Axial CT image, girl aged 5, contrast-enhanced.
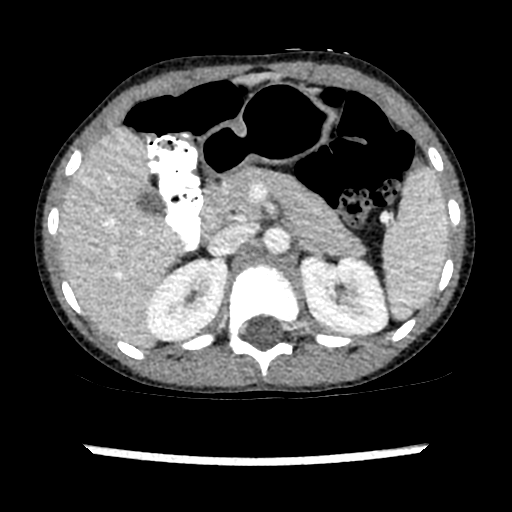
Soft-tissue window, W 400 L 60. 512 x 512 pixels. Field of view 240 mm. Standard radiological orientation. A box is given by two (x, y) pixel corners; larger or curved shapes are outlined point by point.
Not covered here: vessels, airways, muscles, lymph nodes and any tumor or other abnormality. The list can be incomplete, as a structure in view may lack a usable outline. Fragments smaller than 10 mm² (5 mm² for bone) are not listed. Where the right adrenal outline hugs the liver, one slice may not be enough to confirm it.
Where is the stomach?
Outline (273, 82) (299, 86) (324, 106) (330, 121) (323, 137) (309, 152) (288, 161) (250, 163) (224, 177) (207, 175) (199, 153) (202, 138) (220, 123) (235, 118) (256, 89).
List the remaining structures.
Liver: outline (115, 126) (134, 133) (145, 147) (148, 185) (133, 194) (133, 208) (163, 221) (174, 235) (178, 247) (176, 257) (151, 289) (144, 305) (143, 327) (157, 344) (152, 348) (142, 348) (111, 335) (90, 318) (68, 280) (60, 252) (59, 220) (66, 192) (88, 152); outline (266, 71) (276, 71) (280, 74) (280, 76) (253, 85) (251, 87) (248, 87) (240, 81) (234, 79) (237, 76)
Large intestine: outline (223, 78) (242, 84) (249, 90) (249, 95) (234, 117) (217, 123) (199, 140) (197, 155) (203, 199) (199, 242) (194, 250) (181, 255) (178, 240) (165, 222) (169, 211) (166, 201) (149, 178) (146, 144) (138, 134) (119, 122) (133, 105) (142, 100); outline (330, 87) (366, 94) (416, 143) (397, 202) (377, 211) (359, 228) (344, 223) (319, 195) (296, 179) (289, 168) (292, 162) (314, 151) (327, 134) (333, 116) (320, 94)
Gallbladder: (134, 187)-(167, 217)
Right kidney: outline (205, 257) (220, 260) (227, 266) (223, 296) (217, 314) (205, 327) (185, 339) (163, 341) (156, 338) (148, 331) (145, 322) (147, 305) (153, 291) (177, 268)
Duodenum: outline (207, 178) (212, 180) (224, 179) (226, 181) (224, 194) (227, 207) (233, 213) (245, 216) (246, 219) (234, 220) (225, 223) (208, 238) (206, 244) (204, 245) (201, 241) (201, 228) (205, 203) (204, 185)
Pancreas: outline (250, 167) (285, 173) (315, 192) (366, 253) (310, 253) (291, 233) (272, 193) (257, 181) (248, 185) (246, 193) (260, 209) (260, 217) (255, 219) (232, 209) (227, 199) (227, 185) (234, 176)
Spinal canal: (244, 315)-(283, 349)
Left kidney: outline (307, 257) (316, 257) (333, 265) (341, 257) (356, 257) (366, 261) (379, 282) (387, 305) (387, 326) (377, 333) (362, 336) (341, 335) (321, 326) (312, 316) (304, 292) (300, 263)
Spleen: outline (416, 160) (433, 171) (443, 193) (447, 220) (446, 252) (439, 282) (429, 301) (405, 319) (394, 321) (385, 284) (382, 248) (385, 232) (399, 211) (404, 184)
Skeleton: (47, 208)-(58, 234); (62, 282)-(80, 312); (65, 150)-(81, 175); (117, 341)-(143, 359); (182, 334)-(212, 350); outline (259, 265) (274, 268) (289, 283) (298, 309) (295, 318) (290, 321) (260, 313) (245, 320) (238, 329) (237, 336) (260, 351) (264, 352) (279, 343) (291, 346) (290, 354) (281, 353) (270, 361) (265, 375) (252, 356) (246, 353) (237, 354) (230, 345) (229, 307) (232, 288) (237, 277) (244, 270); (316, 334)-(350, 347); (392, 319)-(415, 341); (428, 147)-(443, 170); (439, 260)-(453, 290); (447, 199)-(460, 225)
Outer skin contour: outline (296, 49) (340, 52) (380, 69) (419, 104) (449, 144) (467, 186) (475, 233) (471, 269) (455, 308) (436, 335) (411, 358) (388, 373) (353, 387) (306, 393) (192, 393) (151, 387) (117, 373) (94, 358) (72, 337) (54, 311) (40, 279) (34, 224) (38, 198) (52, 161) (73, 131) (109, 93) (148, 66) (186, 56) (266, 54)